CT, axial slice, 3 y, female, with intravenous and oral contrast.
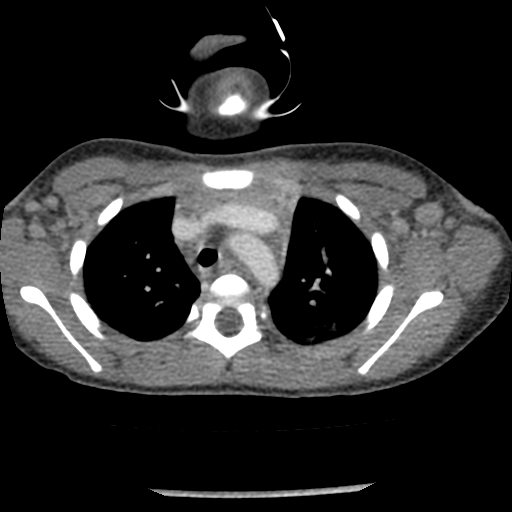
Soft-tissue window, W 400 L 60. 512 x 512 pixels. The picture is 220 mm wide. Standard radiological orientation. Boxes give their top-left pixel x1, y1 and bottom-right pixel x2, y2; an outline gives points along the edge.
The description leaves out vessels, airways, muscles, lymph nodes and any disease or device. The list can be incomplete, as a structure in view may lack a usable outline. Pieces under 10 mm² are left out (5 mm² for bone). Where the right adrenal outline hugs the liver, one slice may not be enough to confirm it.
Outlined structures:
- Spinal canal: x1=215 y1=308 x2=242 y2=335
- Right lung: outline [162, 198, 173, 199, 171, 235, 199, 283, 199, 293, 179, 327, 161, 337, 140, 340, 111, 326, 97, 314, 86, 293, 84, 261, 89, 246, 119, 213, 136, 204]; 21.3 cm²
- Left lung: outline [302, 198, 329, 204, 351, 221, 371, 248, 377, 278, 375, 295, 359, 323, 345, 333, 339, 333, 331, 325, 303, 343, 279, 330, 269, 303, 271, 293, 283, 276, 294, 213]; 20.1 cm²
- Bones: outline [24, 286, 35, 287, 44, 295, 64, 327, 81, 347, 100, 366, 101, 368, 98, 371, 92, 369, 86, 358, 66, 337, 53, 317, 44, 308, 36, 303, 28, 302, 22, 297, 20, 290]; x1=70 y1=240 x2=85 y2=274; outline [73, 293, 77, 294, 87, 304, 95, 315, 98, 321, 97, 329, 102, 336, 101, 337, 98, 337, 93, 334, 77, 316, 70, 300, 70, 296]; x1=98 y1=198 x2=122 y2=224; x1=188 y1=305 x2=198 y2=320; outline [207, 303, 216, 303, 221, 306, 215, 315, 214, 326, 224, 337, 233, 337, 241, 331, 244, 322, 242, 315, 238, 310, 237, 303, 249, 303, 254, 309, 256, 329, 261, 335, 260, 338, 227, 357, 211, 344, 189, 334, 199, 325, 202, 319, 202, 308]; x1=203 y1=170 x2=252 y2=188; x1=210 y1=274 x2=247 y2=303; x1=222 y1=98 x2=240 y2=112; x1=336 y1=195 x2=359 y2=218; outline [430, 291, 440, 292, 442, 295, 442, 300, 437, 305, 421, 311, 412, 318, 406, 324, 395, 340, 374, 361, 367, 371, 365, 373, 361, 373, 358, 370, 359, 368, 394, 334, 408, 316, 420, 296, 423, 293]; outline [388, 285, 391, 286, 393, 289, 389, 304, 378, 322, 373, 327, 368, 329, 368, 315, 372, 305, 381, 290]; x1=372 y1=233 x2=388 y2=268
- Skin surface: outline [210, 38, 222, 39, 226, 46, 225, 57, 256, 72, 269, 88, 271, 106, 257, 134, 259, 142, 359, 142, 399, 151, 429, 167, 510, 229, 510, 300, 494, 320, 455, 356, 417, 379, 379, 391, 280, 398, 111, 391, 84, 385, 52, 371, 35, 362, 20, 348, 1, 305, 4, 301, 0, 281, 1, 211, 51, 161, 83, 142, 123, 138, 161, 144, 185, 143, 189, 135, 180, 105, 198, 68, 200, 46]